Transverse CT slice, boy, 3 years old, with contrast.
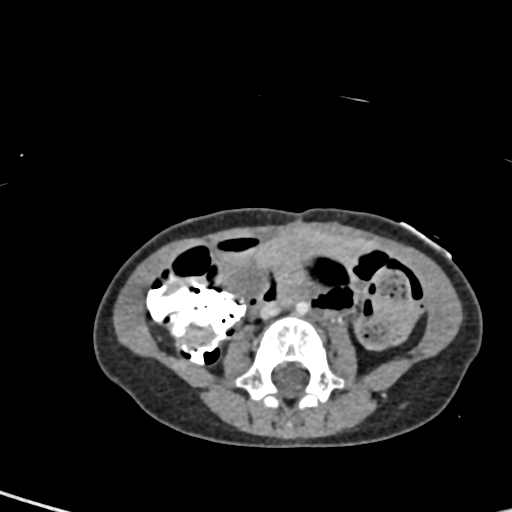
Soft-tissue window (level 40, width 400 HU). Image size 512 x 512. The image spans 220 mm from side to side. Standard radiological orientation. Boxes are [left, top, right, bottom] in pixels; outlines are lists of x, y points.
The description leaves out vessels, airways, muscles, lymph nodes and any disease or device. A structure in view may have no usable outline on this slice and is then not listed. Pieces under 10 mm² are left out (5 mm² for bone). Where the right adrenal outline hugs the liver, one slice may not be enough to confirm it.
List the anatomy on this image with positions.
The small bowel is at outline 287,229 326,231 369,242 389,253 385,264 361,289 353,313 318,320 312,306 304,300 286,309 275,303 264,304 253,311 248,309 248,298 254,298 264,290 266,270 252,255 222,263 212,244 229,236 with a hole 318,250 328,251 348,265 353,275 351,286 318,288 305,278 301,264 308,254. The large bowel is at outline 197,243 211,247 221,266 226,289 241,296 246,303 241,327 222,344 219,362 210,367 179,357 170,332 152,321 145,305 146,289 152,279 178,252; [302, 252, 351, 287]; outline 392,256 409,265 423,280 427,290 427,304 403,342 372,350 365,347 354,333 361,294. The bladder is at [224, 258, 265, 296]. Bone: outline 288,317 307,322 315,330 325,352 329,371 338,374 343,381 341,387 333,388 324,401 318,399 314,406 299,405 308,394 306,388 310,381 310,371 297,360 284,360 275,365 270,372 270,379 276,391 266,395 277,401 275,406 268,406 264,402 265,395 254,399 246,388 236,383 254,364 265,332 278,320. Body surface (skin): outline 238,208 337,208 366,212 407,224 443,248 471,286 482,319 478,351 446,406 424,424 380,441 337,447 250,447 209,441 177,431 148,414 110,380 96,357 93,331 98,307 115,274 136,250 166,228 197,216.